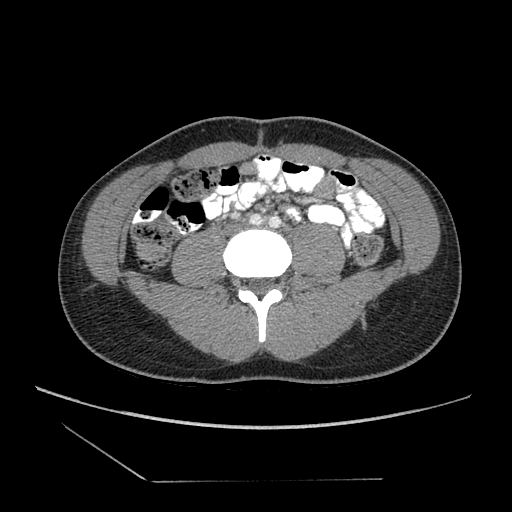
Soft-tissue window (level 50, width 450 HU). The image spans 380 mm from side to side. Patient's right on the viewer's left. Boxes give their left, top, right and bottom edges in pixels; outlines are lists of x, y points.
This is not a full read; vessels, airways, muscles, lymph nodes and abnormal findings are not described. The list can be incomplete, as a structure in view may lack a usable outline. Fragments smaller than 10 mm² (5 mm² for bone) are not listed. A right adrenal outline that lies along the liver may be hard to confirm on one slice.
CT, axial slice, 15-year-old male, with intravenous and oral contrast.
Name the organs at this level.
Small bowel and large bowel.
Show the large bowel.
Outline (197, 168) (214, 168) (219, 176) (217, 187) (201, 199) (206, 223) (177, 241) (166, 265) (149, 270) (142, 268) (134, 255) (130, 234) (136, 210) (160, 184); left=352, top=235, right=384, bottom=266; area 34.4 cm².
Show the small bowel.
Outline (258, 154) (351, 173) (382, 208) (385, 222) (374, 231) (353, 235) (347, 251) (336, 225) (321, 221) (295, 223) (281, 214) (281, 204) (309, 207) (328, 201) (299, 191) (269, 193) (242, 211) (231, 211) (209, 219) (202, 200) (218, 188) (220, 178) (217, 169) (244, 162); area 45.9 cm².
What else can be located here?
- Bone: outline (251, 230) (279, 234) (289, 246) (292, 254) (291, 261) (280, 275) (241, 277) (235, 275) (226, 267) (223, 253) (227, 245) (239, 234); outline (272, 289) (279, 290) (282, 296) (277, 302) (272, 303) (268, 308) (266, 316) (266, 337) (261, 342) (258, 339) (258, 323) (256, 312) (249, 302) (243, 302) (239, 298) (238, 292) (240, 290) (249, 290) (256, 296) (259, 301) (261, 301) (265, 295)
- Body surface (skin): outline (220, 116) (256, 119) (306, 116) (328, 120) (397, 153) (433, 183) (449, 209) (457, 234) (461, 285) (453, 317) (427, 354) (394, 373) (354, 383) (316, 384) (256, 379) (216, 385) (166, 381) (128, 373) (98, 357) (79, 339) (64, 313) (58, 287) (60, 248) (74, 208) (97, 180) (129, 156) (178, 128)